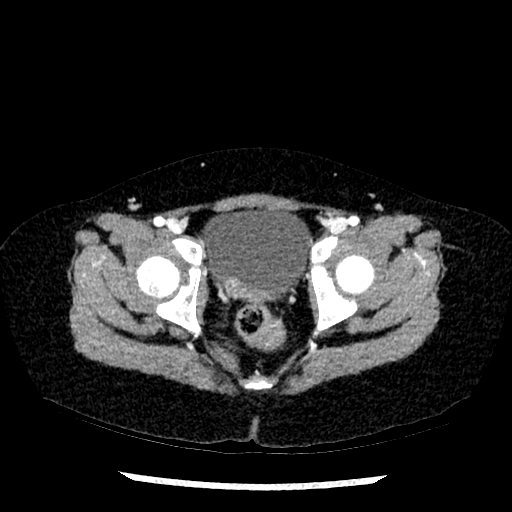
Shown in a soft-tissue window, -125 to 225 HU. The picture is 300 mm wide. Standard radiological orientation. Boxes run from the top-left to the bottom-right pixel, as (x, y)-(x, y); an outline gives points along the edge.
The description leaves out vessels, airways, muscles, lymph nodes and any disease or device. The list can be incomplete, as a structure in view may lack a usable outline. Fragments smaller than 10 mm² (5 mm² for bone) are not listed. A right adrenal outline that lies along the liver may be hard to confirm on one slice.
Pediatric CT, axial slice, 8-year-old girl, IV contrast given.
Outlined structures:
Upper right femur at (136, 256)-(179, 297). The bladder is at outline (245, 210) (289, 212) (301, 219) (309, 231) (309, 250) (303, 269) (284, 292) (254, 289) (233, 276) (217, 279) (212, 274) (203, 232) (205, 223) (218, 214). The uterus with cervix is at outline (232, 277) (246, 288) (267, 294) (278, 294) (280, 297) (276, 301) (230, 299) (224, 293) (221, 281) (226, 278). Rectum: (235, 302)-(287, 353). Upper left femur: (336, 254)-(374, 293). Remaining bones at outline (192, 267) (198, 268) (200, 271) (195, 306) (195, 315) (199, 326) (199, 331) (197, 334) (194, 331) (160, 316) (156, 311) (156, 308) (159, 304) (168, 302) (173, 299) (182, 286) (187, 286) (189, 284) (189, 270); (172, 238)-(202, 265); (246, 380)-(271, 388); (311, 236)-(337, 263); outline (315, 265) (323, 267) (327, 275) (331, 278) (337, 293) (348, 301) (353, 300) (357, 307) (351, 315) (321, 330) (317, 328) (319, 311) (314, 287) (311, 281) (311, 270). The body surface (skin) is at outline (255, 146) (287, 148) (323, 156) (426, 198) (476, 210) (510, 230) (510, 298) (485, 367) (463, 399) (429, 419) (367, 437) (315, 447) (278, 449) (251, 443) (201, 445) (151, 437) (85, 417) (43, 395) (24, 363) (1, 297) (1, 241) (25, 220) (52, 206) (93, 196) (183, 158).